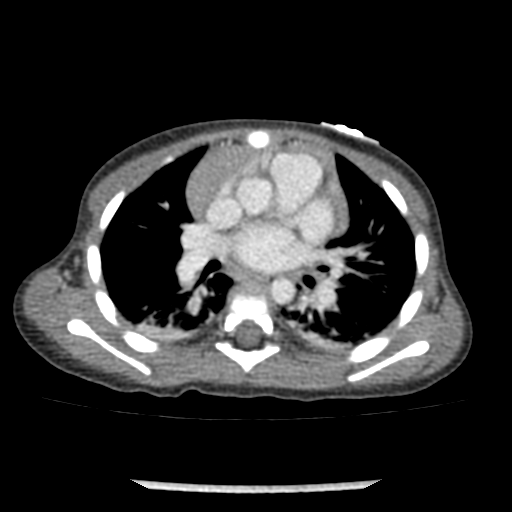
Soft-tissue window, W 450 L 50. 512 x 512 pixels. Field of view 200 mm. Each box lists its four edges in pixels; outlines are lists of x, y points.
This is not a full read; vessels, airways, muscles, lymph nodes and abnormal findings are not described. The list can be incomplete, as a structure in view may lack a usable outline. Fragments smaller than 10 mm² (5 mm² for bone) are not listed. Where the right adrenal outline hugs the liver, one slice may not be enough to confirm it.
Transverse CT slice, boy, younger than 2 years, IV and oral contrast given.
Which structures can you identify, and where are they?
| Organ or tissue | Where |
|---|---|
| Spinal canal | left=236, top=323, right=260, bottom=346 |
| Right lung | outline (195, 147) (203, 148) (204, 153) (187, 183) (186, 196) (193, 221) (181, 236) (178, 276) (184, 288) (197, 297) (203, 290) (202, 271) (208, 263) (217, 261) (232, 280) (231, 289) (223, 307) (197, 327) (185, 329) (171, 323) (132, 323) (121, 315) (106, 289) (100, 256) (102, 236) (132, 190) (157, 169) |
| Left lung | outline (343, 161) (355, 166) (384, 192) (413, 239) (414, 274) (405, 299) (384, 325) (360, 334) (346, 333) (339, 329) (337, 323) (344, 278) (355, 274) (355, 266) (370, 254) (363, 243) (348, 246) (341, 243) (351, 221) (348, 199) (338, 171) (338, 165) |
| Heart | outline (271, 153) (297, 153) (316, 160) (323, 172) (334, 213) (331, 230) (322, 247) (304, 263) (284, 271) (258, 269) (237, 260) (222, 244) (211, 222) (212, 202) (222, 183) (240, 167) |
| Thymus | outline (232, 145) (247, 146) (252, 152) (243, 164) (227, 174) (220, 182) (201, 216) (198, 218) (194, 217) (187, 198) (187, 184) (192, 173) (208, 153) (218, 147); outline (303, 141) (312, 142) (324, 147) (332, 156) (335, 174) (345, 200) (346, 206) (347, 225) (343, 232) (341, 232) (340, 230) (336, 205) (329, 192) (328, 171) (326, 165) (319, 157) (313, 153) (303, 151) (299, 148) (299, 144) |
| Esophagus | left=234, top=266, right=268, bottom=282 |
| Bones | outline (73, 319) (80, 319) (83, 321) (105, 342) (123, 354) (142, 363) (149, 369) (150, 372) (148, 374) (145, 374) (128, 362) (119, 358) (91, 338) (73, 334) (70, 332) (67, 328) (67, 324); left=87, top=245, right=100, bottom=283; left=95, top=291, right=117, bottom=325; left=100, top=191, right=124, bottom=229; left=124, top=331, right=157, bottom=352; outline (217, 343) (227, 343) (232, 348) (244, 352) (259, 351) (264, 349) (268, 345) (277, 346) (279, 349) (275, 353) (256, 363) (249, 370) (246, 371) (235, 360) (218, 349) (216, 347); outline (238, 295) (246, 297) (252, 296) (257, 298) (263, 297) (266, 304) (266, 312) (271, 319) (272, 323) (271, 333) (266, 333) (259, 324) (252, 319) (248, 318) (243, 319) (232, 330) (225, 330) (224, 324) (226, 321) (226, 317) (232, 311) (232, 302); left=248, top=131, right=269, bottom=148; outline (421, 340) (426, 341) (429, 346) (427, 350) (422, 354) (399, 359) (360, 379) (354, 381) (348, 379) (351, 375) (365, 370) (391, 357) (409, 345); left=349, top=337, right=388, bottom=362; left=382, top=180, right=407, bottom=213; left=399, top=291, right=422, bottom=326; left=415, top=234, right=428, bottom=273 |
| Skin surface | outline (239, 118) (320, 122) (351, 128) (390, 150) (417, 173) (435, 204) (447, 263) (470, 320) (469, 347) (453, 371) (425, 389) (388, 398) (292, 401) (204, 394) (163, 397) (119, 391) (76, 377) (48, 362) (29, 345) (16, 322) (16, 294) (25, 278) (52, 257) (69, 238) (82, 196) (95, 173) (117, 153) (148, 136) (193, 123) |